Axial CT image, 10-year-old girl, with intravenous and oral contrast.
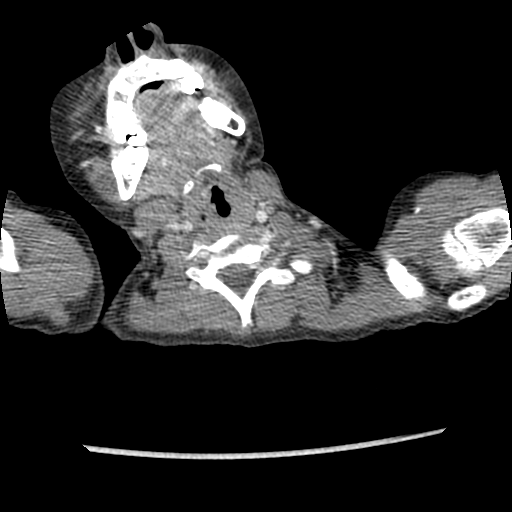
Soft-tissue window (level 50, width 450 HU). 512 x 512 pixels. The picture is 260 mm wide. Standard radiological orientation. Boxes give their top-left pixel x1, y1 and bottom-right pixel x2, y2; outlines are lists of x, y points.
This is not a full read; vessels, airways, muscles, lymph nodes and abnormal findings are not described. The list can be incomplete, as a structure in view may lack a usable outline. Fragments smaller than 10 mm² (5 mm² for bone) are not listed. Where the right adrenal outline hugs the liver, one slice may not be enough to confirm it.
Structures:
The esophagus is at x1=214 y1=217 x2=246 y2=236. Spinal canal at x1=222 y1=264 x2=254 y2=291. Bones: x1=0 y1=229 x2=17 y2=271; outline [142, 55, 155, 59, 183, 60, 195, 74, 201, 76, 203, 87, 188, 93, 176, 79, 165, 78, 148, 81, 134, 92, 133, 108, 141, 117, 139, 139, 147, 148, 150, 157, 141, 172, 135, 192, 131, 197, 123, 199, 120, 197, 111, 163, 127, 144, 114, 136, 114, 127, 107, 120, 108, 86, 123, 66]; x1=184 y1=181 x2=193 y2=193; outline [248, 244, 267, 245, 265, 250, 261, 252, 258, 261, 251, 264, 243, 262, 231, 263, 220, 267, 215, 274, 240, 299, 244, 298, 258, 273, 263, 269, 274, 267, 279, 270, 288, 270, 293, 275, 293, 279, 288, 283, 281, 284, 275, 284, 270, 279, 266, 280, 255, 295, 249, 313, 250, 321, 244, 326, 239, 312, 227, 299, 217, 291, 204, 288, 190, 277, 187, 271, 191, 267, 201, 270, 208, 265, 208, 261, 212, 256, 227, 256]; outline [233, 235, 236, 235, 237, 237, 218, 252, 208, 251, 204, 256, 194, 255, 188, 257, 195, 243, 209, 246, 223, 237]; outline [207, 97, 219, 102, 223, 102, 243, 120, 245, 128, 240, 135, 234, 135, 227, 131, 219, 129, 202, 117, 201, 110, 198, 107, 198, 105, 201, 104]; x1=207 y1=163 x2=221 y2=171; x1=292 y1=260 x2=309 y2=272; outline [392, 258, 397, 260, 422, 287, 423, 294, 420, 297, 408, 299, 402, 295, 396, 288, 388, 274, 388, 268, 390, 265, 389, 260]; outline [494, 208, 501, 208, 507, 213, 510, 244, 494, 263, 489, 266, 482, 264, 479, 269, 469, 273, 457, 267, 457, 261, 445, 251, 444, 237, 448, 231, 453, 234, 456, 225, 463, 220, 479, 212]; x1=448 y1=286 x2=485 y2=308. The skin surface is at outline [154, 36, 207, 48, 235, 70, 255, 108, 267, 159, 287, 194, 300, 206, 360, 244, 368, 244, 378, 236, 393, 199, 416, 178, 436, 171, 480, 172, 494, 176, 510, 207, 510, 293, 459, 321, 415, 325, 350, 341, 303, 340, 261, 346, 167, 346, 123, 339, 102, 329, 52, 334, 14, 323, 1, 302, 0, 282, 1, 211, 10, 200, 21, 199, 57, 208, 76, 219, 91, 242, 109, 286, 120, 283, 134, 264, 136, 254, 128, 237, 90, 206, 66, 179, 52, 145, 50, 113, 59, 93, 75, 78, 108, 54, 127, 52].